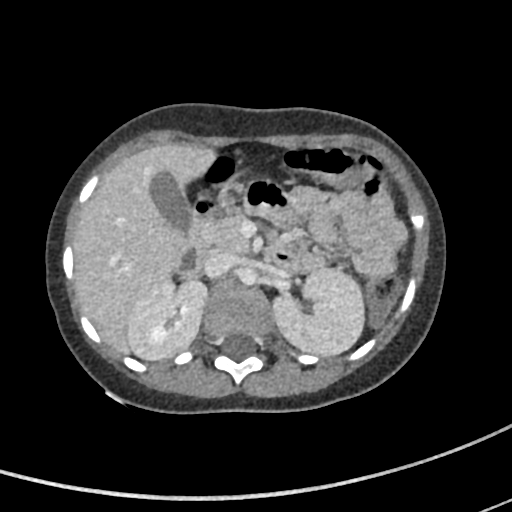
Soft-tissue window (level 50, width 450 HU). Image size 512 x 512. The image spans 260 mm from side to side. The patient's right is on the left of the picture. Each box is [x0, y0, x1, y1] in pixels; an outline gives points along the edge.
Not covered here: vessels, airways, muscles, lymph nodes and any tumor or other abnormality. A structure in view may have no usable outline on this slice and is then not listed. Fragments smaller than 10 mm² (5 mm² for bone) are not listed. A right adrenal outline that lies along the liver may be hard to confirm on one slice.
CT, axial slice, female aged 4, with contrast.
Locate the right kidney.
Outline 166,280 175,286 201,281 207,291 205,305 195,338 185,350 162,359 146,360 137,356 128,343 130,314 137,299 146,289.
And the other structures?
Liver: outline 164,145 209,149 215,153 215,158 200,176 186,182 183,189 168,168 156,171 147,180 149,197 160,217 187,239 175,254 171,275 147,286 134,300 125,328 130,352 124,354 103,340 79,307 75,237 81,215 105,176 131,156
Gallbladder: outline 162,170 168,170 175,177 191,210 191,220 187,233 182,233 169,223 162,216 152,199 149,188 150,179
Duodenum: outline 205,189 211,191 216,202 215,218 203,224 199,229 201,237 208,249 208,258 203,264 203,272 200,277 182,281 176,271 176,259 179,250 191,238 189,231 192,224 194,203 198,193; outline 267,246 272,246 292,253 299,261 299,271 296,273 291,273 276,265 270,257 263,253 264,248
Pancreas: outline 233,215 241,215 242,217 240,221 240,233 247,240 247,252 242,257 225,252 218,252 214,255 211,255 210,248 202,234 202,228 215,220
Large intestine: outline 220,154 227,154 234,158 237,167 235,173 224,181 218,183 204,182 203,176 209,170; outline 332,147 339,147 345,152 370,154 382,162 384,169 376,171 360,187 336,190 310,173 289,169 282,161 282,155 286,150; outline 396,272 400,275 403,282 403,294 388,316 383,327 379,330 372,330 368,326 367,320 364,291 365,284 372,276 388,275
Spinal canal: outline 230,335 244,335 250,337 255,343 255,352 241,361 236,361 223,353 221,351 222,343
Small intestine: outline 377,172 387,173 397,216 408,232 407,241 397,252 398,266 394,271 367,277 360,275 351,254 364,250 348,243 344,227 336,221 332,225 338,234 336,243 321,245 314,242 308,247 311,253 325,256 325,264 303,274 300,258 290,249 269,243 266,232 275,229 282,243 307,237 307,233 301,228 290,228 284,232 263,217 248,215 243,206 248,184 257,179 276,183 284,193 294,185 313,186 330,193 359,190
Left kidney: outline 323,268 335,268 349,276 358,286 363,301 364,320 358,338 345,351 334,355 310,353 293,345 281,332 273,311 273,300 287,296 295,302 303,315 310,316 314,311 313,305 303,296 302,287 310,274
Skeleton: [63, 247, 72, 277]; [80, 177, 97, 201]; [81, 317, 99, 341]; [124, 357, 145, 371]; [175, 352, 191, 364]; outline 220,356 225,356 237,364 253,356 262,362 262,366 258,370 250,371 239,382 236,382 234,377 228,371 216,367 214,362; [299, 355, 317, 364]; [350, 340, 374, 359]; [401, 280, 414, 310]; [412, 215, 423, 227]
Outer skin contour: outline 178,103 252,108 306,107 339,112 380,129 416,163 429,183 442,215 445,273 429,330 413,355 391,377 355,397 303,411 163,413 115,400 80,365 62,337 47,291 46,238 52,214 72,174 101,141 144,112